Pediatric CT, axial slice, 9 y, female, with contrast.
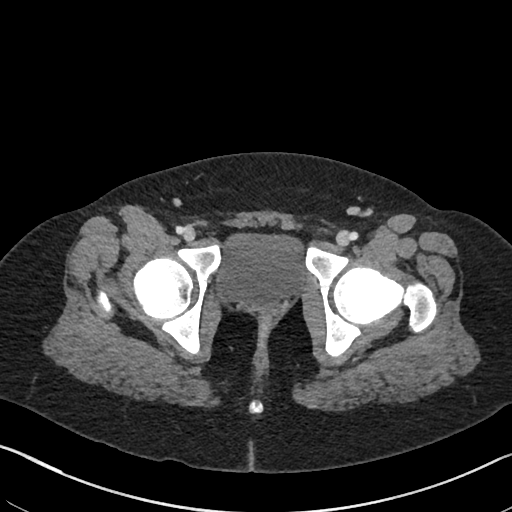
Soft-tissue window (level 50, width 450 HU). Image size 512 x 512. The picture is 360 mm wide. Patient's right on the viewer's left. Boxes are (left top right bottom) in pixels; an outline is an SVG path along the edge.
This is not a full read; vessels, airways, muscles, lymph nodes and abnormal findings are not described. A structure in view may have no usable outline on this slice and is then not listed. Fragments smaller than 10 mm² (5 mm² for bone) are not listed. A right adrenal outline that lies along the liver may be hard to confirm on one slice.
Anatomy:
Urinary bladder: outline M236 233L297 238L303 246L302 288L272 304L220 300L216 294L215 276L222 263L224 245Z. Rectum at (258 311 272 354). Right femoral head at (98 290 111 311); outline M160 257L172 259L181 264L193 282L187 308L175 317L163 319L150 317L143 311L133 283L134 276L140 268L148 261Z. The left proximal femur is at outline M358 267L372 268L403 287L410 284L426 286L433 295L436 306L431 324L421 331H413L409 325L411 310L405 303H400L380 319L370 323H354L343 317L334 301V288L347 271Z. Other bones at outline M211 245H216L219 248L220 262L205 281L206 286L203 293L198 324L199 348L195 353H192L165 331L162 326L172 318L175 319L191 309L197 302L199 296L200 288L196 271L178 255V251L185 248H201Z; (251 403 261 411); outline M310 247H315L348 260L332 279L327 291V300L331 311L349 324H353L360 333L337 356L331 355L325 348L326 320L320 281L307 268L305 262L307 251Z. The skin surface is at outline M246 152L308 154L361 168L403 186L437 208L473 216L508 240L511 244V404L453 437L390 459L317 473L255 475L201 471L175 461L139 459L83 439L1 400V256L42 222L85 206L126 182L182 164Z.